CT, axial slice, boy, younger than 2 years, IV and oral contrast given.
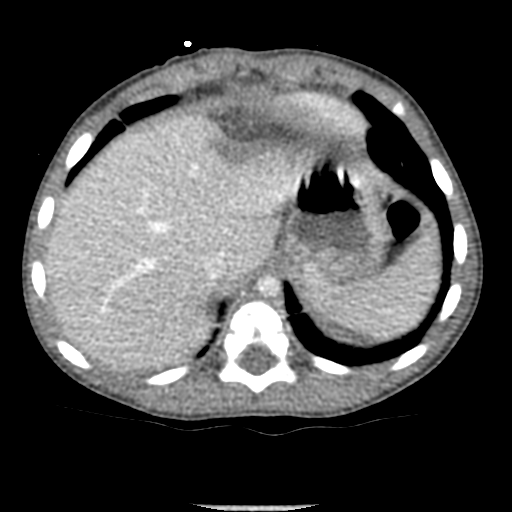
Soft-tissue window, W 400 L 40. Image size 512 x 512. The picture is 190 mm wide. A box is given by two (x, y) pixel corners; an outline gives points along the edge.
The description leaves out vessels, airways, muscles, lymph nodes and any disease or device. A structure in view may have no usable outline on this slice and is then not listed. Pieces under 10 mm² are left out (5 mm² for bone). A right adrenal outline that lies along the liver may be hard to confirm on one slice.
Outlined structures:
Spinal canal: (240, 342)-(273, 373)
Right lung: outline (113, 120) (120, 124) (122, 129) (108, 140) (91, 157) (82, 163) (98, 135); (124, 97)-(173, 121)
Left lung: outline (287, 286) (295, 295) (301, 310) (326, 337) (337, 343) (356, 348) (370, 348) (397, 340) (416, 329) (432, 313) (432, 315) (424, 334) (411, 348) (382, 361) (362, 365) (347, 365) (313, 353) (299, 340) (286, 309) (285, 289); outline (360, 91) (376, 99) (403, 123) (424, 153) (433, 179) (445, 198) (453, 229) (453, 253) (447, 268) (447, 288) (437, 305) (446, 270) (438, 222) (421, 199) (383, 171) (371, 157) (367, 142) (371, 124) (353, 100) (353, 95)
Heart: outline (292, 89) (332, 92) (350, 99) (367, 119) (368, 130) (357, 141) (340, 142) (322, 138) (282, 121) (268, 110) (267, 101) (278, 91)
Liver: outline (187, 115) (204, 116) (215, 125) (217, 140) (213, 150) (227, 160) (242, 162) (269, 153) (291, 152) (306, 161) (278, 214) (277, 235) (267, 257) (242, 282) (219, 289) (208, 298) (206, 305) (211, 327) (202, 343) (188, 357) (173, 365) (141, 371) (113, 369) (78, 349) (58, 323) (46, 272) (46, 253) (52, 227) (73, 187) (111, 147) (130, 134)
Spleen: outline (427, 232) (433, 234) (436, 250) (434, 290) (424, 314) (407, 330) (386, 339) (372, 339) (326, 319) (311, 306) (303, 286) (304, 265) (315, 265) (326, 280) (335, 284) (362, 282) (394, 266)
Stomach: outline (338, 150) (348, 152) (361, 166) (377, 204) (384, 238) (384, 256) (380, 266) (373, 273) (351, 281) (334, 281) (317, 263) (290, 261) (282, 253) (286, 215) (296, 185) (318, 159)
Large intestine: (382, 192)-(423, 253)
Skeleton: (31, 262)-(45, 296); (38, 197)-(54, 228); (58, 341)-(88, 367); (66, 133)-(91, 167); (149, 368)-(185, 384); outline (251, 302) (262, 302) (268, 305) (280, 317) (281, 331) (288, 341) (284, 361) (295, 377) (291, 382) (273, 381) (258, 392) (239, 381) (224, 381) (220, 377) (220, 373) (229, 361) (224, 341) (228, 334) (234, 333) (230, 328) (231, 320) (242, 306) with a hole (258, 339) (265, 343) (281, 361) (265, 373) (254, 376) (237, 366) (233, 360) (247, 344); (315, 358)-(346, 374); (393, 345)-(425, 369); (431, 159)-(452, 195); (441, 284)-(460, 319); (454, 225)-(467, 263)
Outer skin contour: outline (209, 47) (320, 50) (359, 62) (381, 73) (416, 103) (455, 171) (473, 213) (481, 244) (482, 280) (475, 310) (455, 345) (433, 369) (375, 405) (348, 415) (323, 419) (254, 417) (183, 421) (161, 418) (116, 403) (75, 381) (51, 359) (32, 328) (22, 289) (25, 231) (37, 189) (66, 134) (85, 110) (122, 81) (174, 56)